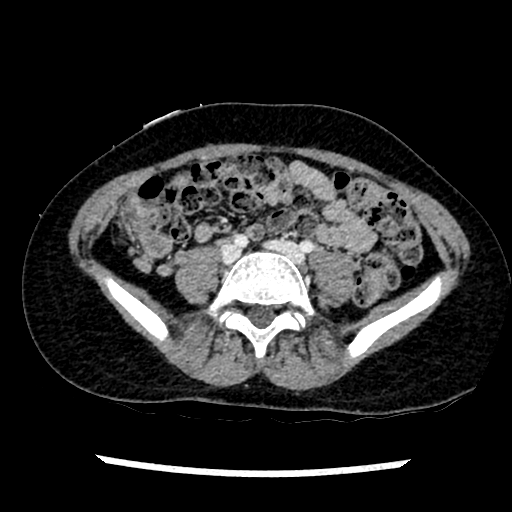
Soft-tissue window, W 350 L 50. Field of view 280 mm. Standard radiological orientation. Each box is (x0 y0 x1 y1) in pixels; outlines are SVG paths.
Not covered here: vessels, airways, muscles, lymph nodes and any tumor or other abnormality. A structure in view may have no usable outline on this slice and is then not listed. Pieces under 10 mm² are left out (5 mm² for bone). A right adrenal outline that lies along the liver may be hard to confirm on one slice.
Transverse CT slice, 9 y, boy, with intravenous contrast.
Anatomy:
[{"structure": "small intestine", "location": ["outline M246 153L273 155L285 162L299 160L325 174L334 191L376 233L375 244L367 251L354 253L301 235L291 228L260 241H252L246 227L255 217L216 205L198 211L188 219L193 226L209 222L212 234L206 241L190 239L182 246L187 257L183 264L174 266L170 277L151 275L130 262L124 248L120 210L124 198L136 184L151 175L170 178L200 160Z"]},
{"structure": "large intestine", "location": ["outline M336 170L364 176L387 186L412 207L421 226L424 249L421 261L399 289L368 308L354 302L352 285L360 259L384 239L349 204L345 195L335 190L332 177Z"]},
{"structure": "skeleton", "location": ["outline M109 280L115 282L152 311L161 320L167 332L163 338H159L147 330L113 296L108 287Z", "outline M255 253L277 254L291 261L305 287L311 312L291 301L259 303L235 298L215 309L212 308L231 271L242 258Z", "outline M226 312L239 314L245 317L259 329L267 327L276 317L285 313H288L292 316L295 314H300L304 321L295 329H281L267 343L264 353L261 356H258L250 339L241 331L229 327L221 319L222 315Z", "outline M436 279L440 282V289L439 294L433 303L387 329L362 353L356 356H353L350 353V344L363 328L403 307L417 297Z"]},
{"structure": "outer skin contour", "location": ["outline M222 102L318 104L364 116L403 141L477 209L510 263V298L487 363L467 394L431 409L380 418L276 411L195 401L118 403L76 388L47 363L32 339L22 302L26 250L46 206L84 167L150 121L176 110Z"]}]